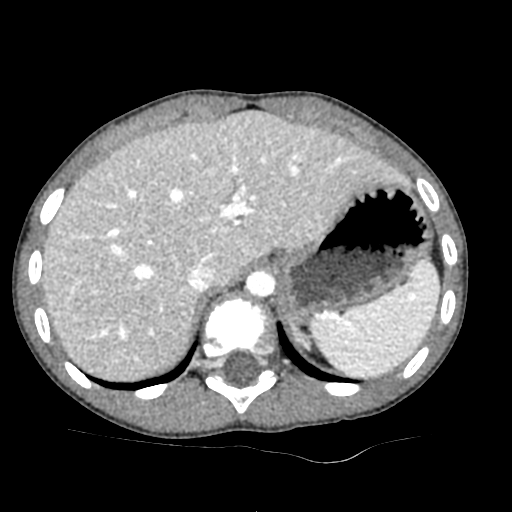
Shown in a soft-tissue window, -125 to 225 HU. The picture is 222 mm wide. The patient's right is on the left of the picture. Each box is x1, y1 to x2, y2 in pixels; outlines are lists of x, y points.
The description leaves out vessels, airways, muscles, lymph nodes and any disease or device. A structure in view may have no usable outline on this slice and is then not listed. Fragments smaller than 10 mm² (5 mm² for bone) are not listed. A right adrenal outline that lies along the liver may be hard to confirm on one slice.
Transverse CT slice, 5-year-old male, contrast-enhanced.
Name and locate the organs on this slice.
Liver: outline [245, 110, 266, 112, 345, 138, 401, 171, 410, 179, 411, 185, 383, 182, 358, 189, 313, 242, 302, 247, 275, 249, 244, 267, 228, 284, 220, 283, 216, 272, 208, 265, 194, 265, 186, 277, 188, 286, 196, 293, 191, 336, 185, 353, 170, 368, 133, 380, 109, 380, 86, 371, 62, 344, 44, 287, 47, 237, 69, 193, 93, 166, 139, 138, 178, 125, 213, 122]. Right lung: outline [186, 359, 186, 364, 183, 370, 177, 376, 161, 383, 154, 383, 152, 385, 146, 385, 138, 388, 116, 388, 107, 386, 102, 383, 110, 382, 115, 384, 133, 384, 145, 380, 151, 380, 153, 378, 158, 378, 171, 372]. The spinal canal is at x1=225 y1=351 x2=257 y2=385. The stomach is at outline [381, 184, 403, 185, 414, 192, 433, 227, 431, 254, 416, 261, 404, 281, 380, 295, 346, 306, 316, 309, 307, 321, 294, 321, 283, 303, 275, 258, 311, 246, 356, 193]. Left lung at outline [279, 327, 293, 349, 307, 363, 318, 370, 337, 377, 339, 379, 319, 379, 303, 371, 287, 355, 284, 350, 279, 334]. Left adrenal gland at x1=289 y1=321 x2=311 y2=351. Spleen: outline [422, 259, 429, 260, 437, 272, 439, 294, 431, 324, 418, 347, 398, 366, 376, 376, 354, 376, 332, 365, 315, 342, 310, 323, 313, 320, 335, 320, 346, 309, 393, 291, 406, 282, 416, 263]. The bones are at x1=28 y1=251 x2=42 y2=283; x1=34 y1=308 x2=49 y2=341; x1=40 y1=189 x2=63 y2=223; x1=65 y1=362 x2=90 y2=388; x1=135 y1=384 x2=166 y2=399; x1=204 y1=298 x2=264 y2=356; outline [266, 370, 269, 370, 273, 373, 272, 376, 275, 378, 274, 383, 268, 389, 258, 394, 241, 413, 224, 395, 213, 390, 206, 383, 206, 379, 208, 377, 218, 376, 226, 385, 242, 389, 249, 386, 254, 386, 259, 381, 258, 378, 262, 372]; x1=325 y1=383 x2=358 y2=396; x1=403 y1=347 x2=428 y2=377; x1=417 y1=179 x2=439 y2=210; x1=440 y1=290 x2=455 y2=323; x1=442 y1=234 x2=457 y2=264. Skin surface: outline [187, 90, 306, 91, 333, 97, 390, 130, 418, 154, 440, 180, 457, 212, 467, 247, 465, 310, 457, 336, 445, 358, 430, 377, 407, 397, 373, 415, 335, 423, 281, 432, 236, 432, 199, 439, 165, 439, 129, 431, 100, 417, 61, 389, 41, 367, 22, 335, 12, 298, 16, 245, 34, 199, 64, 159, 102, 125, 143, 104].